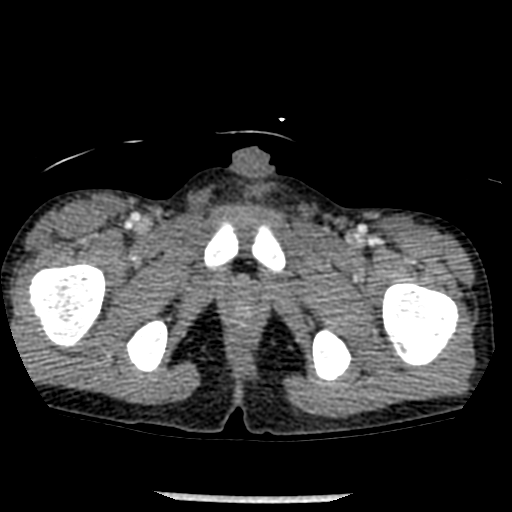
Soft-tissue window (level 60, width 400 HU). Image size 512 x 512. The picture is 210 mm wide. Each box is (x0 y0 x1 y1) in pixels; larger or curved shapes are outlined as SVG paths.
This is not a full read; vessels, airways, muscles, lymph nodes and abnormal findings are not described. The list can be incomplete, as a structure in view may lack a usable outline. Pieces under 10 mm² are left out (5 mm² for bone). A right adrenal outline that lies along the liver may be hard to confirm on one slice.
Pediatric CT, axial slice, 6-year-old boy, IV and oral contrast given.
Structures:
[{"structure": "rectum", "location": ["(229 302 255 334)"]},
{"structure": "right proximal femur", "location": ["outline M72 265L96 268L103 277L104 287L100 308L93 322L75 342L61 345L49 338L39 320L30 298V284L34 276L42 270Z"]},
{"structure": "left proximal femur", "location": ["outline M394 284H411L444 294L456 307V323L449 339L439 353L426 363L412 364L403 361L388 337L383 323V305L387 289Z"]},
{"structure": "other bones", "location": ["(127 321 167 371)", "(204 223 238 267)", "(252 226 285 271)", "(312 330 350 380)"]},
{"structure": "skin surface", "location": ["outline M247 147L259 149L281 170L337 202L356 207L424 212L449 222L468 238L482 262L489 284L493 343L479 379L459 406L434 417L383 427L279 436L256 433L240 425L209 433L150 426H113L64 415L44 398L21 357L1 306L4 302L1 255L23 223L46 201L73 190L107 188L147 196L167 194L199 172Z"]}]